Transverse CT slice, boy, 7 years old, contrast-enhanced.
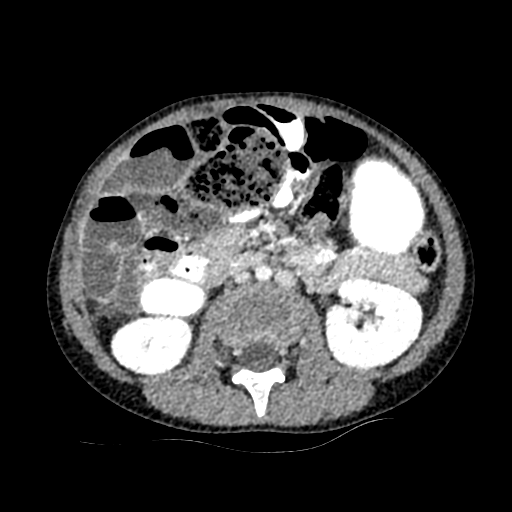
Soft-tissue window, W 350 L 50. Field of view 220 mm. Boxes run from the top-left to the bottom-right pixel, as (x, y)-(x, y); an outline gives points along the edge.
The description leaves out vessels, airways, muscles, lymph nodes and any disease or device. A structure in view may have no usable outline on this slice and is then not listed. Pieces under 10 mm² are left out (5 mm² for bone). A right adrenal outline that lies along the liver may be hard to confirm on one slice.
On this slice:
The spinal canal is at (249, 344)-(276, 370). Stomach at outline (372, 156) (384, 158) (397, 166) (413, 183) (423, 203) (421, 229) (411, 247) (401, 255) (368, 249) (356, 242) (348, 229) (350, 178) (355, 166) (364, 158). Pancreas at (190, 228)-(242, 258); outline (354, 246) (360, 246) (370, 252) (387, 256) (410, 255) (429, 285) (420, 294) (415, 295) (388, 281) (363, 276) (347, 278) (329, 293) (315, 291) (306, 283) (306, 279) (309, 277) (327, 274) (340, 254). Duodenum: (282, 245)-(309, 266). Small intestine: outline (153, 231) (193, 238) (189, 248) (208, 259) (220, 260) (250, 251) (268, 257) (213, 286) (206, 306) (198, 315) (145, 315) (142, 295) (147, 281) (139, 255) (144, 239); outline (245, 103) (265, 103) (295, 112) (300, 118) (302, 127) (300, 151) (312, 166) (322, 164) (322, 167) (311, 190) (297, 206) (294, 215) (287, 210) (276, 209) (264, 214) (246, 228) (238, 225) (226, 227) (228, 218) (273, 203) (288, 173) (286, 151) (267, 128) (245, 123) (233, 124) (222, 117) (221, 113) (226, 108); (297, 226)-(336, 277). Large intestine: outline (203, 115) (215, 115) (228, 125) (250, 125) (266, 130) (285, 155) (285, 177) (279, 191) (270, 203) (229, 215) (222, 227) (198, 237) (151, 229) (142, 239) (137, 256) (145, 280) (140, 295) (141, 311) (125, 313) (96, 301) (82, 284) (79, 246) (84, 218) (100, 185) (139, 137) (162, 126); outline (315, 114) (336, 116) (358, 126) (368, 135) (367, 147) (362, 156) (338, 162) (347, 175) (346, 199) (338, 219) (325, 230) (300, 222) (302, 205) (312, 194) (324, 167) (333, 162) (314, 164) (302, 150) (305, 141) (302, 119) (305, 115); (413, 230)-(444, 273). The right kidney is at outline (148, 316) (178, 318) (186, 322) (191, 330) (191, 338) (185, 355) (165, 373) (147, 375) (130, 371) (120, 365) (110, 351) (110, 339) (119, 328) (132, 320). Left kidney at outline (358, 278) (383, 282) (407, 292) (415, 297) (421, 308) (421, 327) (412, 344) (396, 358) (376, 367) (352, 367) (338, 361) (333, 357) (326, 338) (327, 311) (342, 301) (338, 295) (340, 286). Skeleton: outline (273, 368) (279, 368) (281, 370) (284, 376) (284, 380) (282, 382) (276, 381) (271, 385) (267, 395) (264, 413) (263, 415) (259, 416) (256, 412) (252, 395) (248, 389) (242, 383) (233, 382) (232, 377) (242, 369) (260, 373). Outer skin contour at outline (275, 93) (308, 94) (343, 106) (394, 132) (429, 164) (453, 199) (471, 245) (474, 291) (467, 326) (454, 354) (428, 385) (404, 403) (365, 423) (309, 434) (205, 434) (173, 429) (107, 399) (80, 376) (62, 352) (52, 329) (47, 304) (48, 265) (54, 241) (82, 176) (118, 138) (182, 100) (216, 94) (247, 96).